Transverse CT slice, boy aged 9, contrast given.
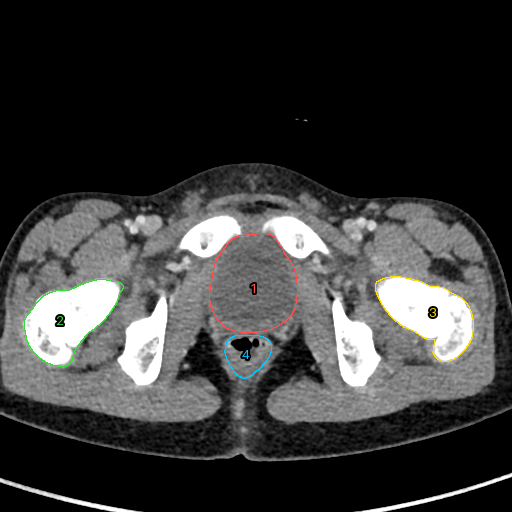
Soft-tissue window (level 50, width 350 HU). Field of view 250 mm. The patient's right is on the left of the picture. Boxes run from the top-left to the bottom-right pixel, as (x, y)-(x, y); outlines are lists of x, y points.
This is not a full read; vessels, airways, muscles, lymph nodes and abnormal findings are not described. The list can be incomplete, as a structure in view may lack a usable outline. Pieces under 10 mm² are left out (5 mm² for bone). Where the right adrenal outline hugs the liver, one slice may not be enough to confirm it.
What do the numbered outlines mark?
1: bladder
2: upper right femur
3: upper left femur
4: rectum
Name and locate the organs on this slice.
Bladder: outline (256, 233) (274, 236) (293, 264) (297, 282) (296, 303) (292, 314) (276, 327) (239, 332) (226, 328) (215, 317) (209, 301) (210, 283) (216, 258) (226, 244) (235, 236); area 17.1 cm²
Rectum: outline (234, 335) (259, 335) (267, 338) (271, 343) (271, 352) (267, 360) (258, 370) (246, 378) (238, 376) (233, 371) (225, 356) (225, 344) (227, 340); area 3.8 cm²
Upper right femur: outline (96, 279) (118, 281) (123, 285) (116, 304) (106, 318) (80, 342) (68, 365) (57, 366) (45, 362) (28, 345) (24, 330) (26, 315) (43, 295) (55, 290) (68, 290); area 12.5 cm²
Upper left femur: outline (390, 276) (443, 287) (467, 303) (473, 319) (472, 337) (457, 357) (449, 361) (437, 359) (432, 352) (433, 339) (426, 339) (403, 327) (388, 314) (376, 294) (375, 283); area 12.2 cm²
Remaining bones: outline (162, 297) (165, 299) (167, 307) (167, 318) (160, 368) (153, 381) (148, 384) (138, 385) (122, 369) (118, 358) (125, 349) (127, 328) (133, 322) (149, 317); outline (218, 216) (228, 216) (233, 218) (239, 226) (239, 233) (234, 233) (215, 253) (206, 257) (199, 256) (187, 248) (180, 247) (182, 239) (194, 226) (210, 218); outline (283, 216) (293, 217) (309, 227) (324, 244) (327, 252) (325, 253) (318, 249) (314, 249) (305, 257) (301, 258) (293, 256) (289, 253) (277, 238) (273, 228) (270, 226) (264, 228) (264, 225) (267, 222) (274, 218) (280, 218); outline (337, 298) (349, 320) (352, 322) (362, 322) (370, 329) (375, 352) (380, 358) (375, 369) (361, 386) (350, 385) (343, 379) (340, 373) (332, 313) (332, 306)
Body surface (skin): outline (235, 163) (282, 166) (355, 196) (408, 196) (439, 200) (471, 216) (489, 238) (510, 282) (510, 412) (398, 447) (304, 461) (190, 460) (141, 455) (82, 443) (1, 417) (0, 257) (1, 248) (23, 219) (39, 204) (61, 194) (147, 194) (204, 170)